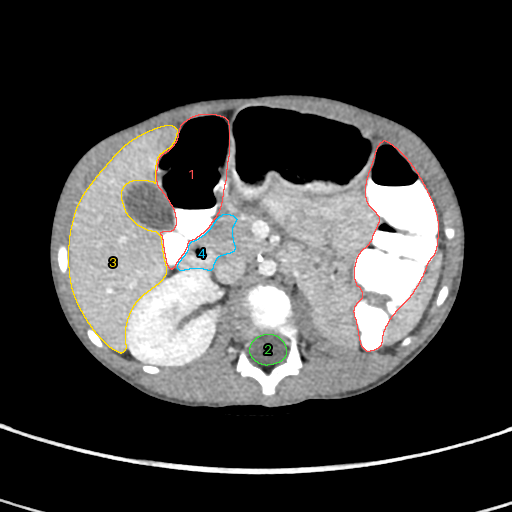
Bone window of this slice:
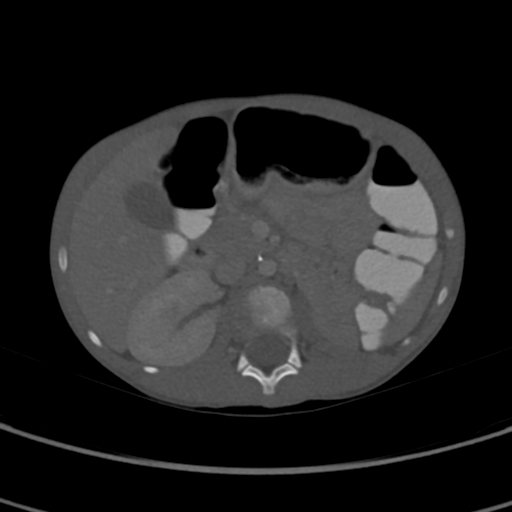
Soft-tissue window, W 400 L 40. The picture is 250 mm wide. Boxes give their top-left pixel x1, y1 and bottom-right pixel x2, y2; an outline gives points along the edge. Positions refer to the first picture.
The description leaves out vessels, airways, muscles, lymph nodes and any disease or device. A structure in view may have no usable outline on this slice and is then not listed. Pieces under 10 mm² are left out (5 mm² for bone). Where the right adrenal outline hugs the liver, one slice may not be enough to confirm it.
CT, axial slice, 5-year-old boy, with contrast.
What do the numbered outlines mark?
1: large bowel
2: vertebral canal
3: liver
4: duodenum
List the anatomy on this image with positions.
The liver is at outline [164, 125, 174, 126, 177, 133, 172, 145, 157, 158, 155, 183, 130, 181, 123, 187, 121, 199, 125, 211, 138, 225, 160, 235, 166, 274, 133, 306, 125, 327, 126, 348, 120, 353, 95, 333, 76, 302, 68, 267, 70, 229, 82, 195, 112, 157, 132, 139]. Gallbladder at x1=123 y1=181 x2=174 y2=230. The right kidney is at outline [189, 270, 204, 271, 219, 297, 189, 311, 177, 326, 181, 328, 198, 315, 219, 306, 219, 319, 207, 349, 194, 360, 179, 366, 155, 365, 138, 360, 127, 346, 127, 326, 136, 304, 169, 277]. Large bowel at outline [198, 114, 216, 114, 228, 120, 226, 180, 216, 217, 203, 233, 188, 242, 171, 269, 166, 263, 160, 232, 172, 230, 176, 218, 172, 206, 157, 185, 157, 163, 176, 141, 180, 125]; outline [383, 140, 407, 158, 425, 185, 437, 214, 438, 238, 435, 253, 418, 285, 385, 327, 381, 345, 366, 351, 360, 344, 353, 312, 362, 297, 354, 279, 354, 266, 379, 221, 366, 201, 365, 184, 376, 148]. Duodenum: outline [222, 214, 230, 214, 237, 219, 232, 228, 232, 236, 235, 245, 234, 251, 219, 256, 211, 270, 202, 268, 179, 270, 177, 264, 187, 251, 189, 243, 203, 235]. Stomach: outline [250, 103, 298, 107, 359, 124, 371, 133, 375, 141, 366, 172, 355, 185, 342, 191, 300, 191, 272, 178, 257, 198, 250, 201, 241, 198, 234, 191, 230, 175, 231, 118, 239, 107]. Pancreas: x1=234 y1=210 x2=264 y2=256. Vertebral canal at x1=249 y1=334 x2=286 y2=365. The small bowel is at outline [273, 179, 292, 190, 312, 195, 338, 194, 363, 180, 363, 198, 377, 221, 368, 242, 357, 252, 352, 265, 351, 276, 360, 292, 352, 307, 358, 351, 337, 345, 317, 329, 305, 296, 278, 264, 276, 252, 288, 235, 259, 200]. The spleen is at outline [438, 252, 442, 255, 439, 274, 435, 287, 421, 315, 414, 326, 403, 337, 394, 343, 388, 345, 384, 344, 383, 337, 389, 323, 414, 294, 425, 275, 428, 265]. Bone at x1=58 y1=247 x2=67 y2=271; x1=88 y1=330 x2=101 y2=346; x1=143 y1=365 x2=158 y2=373; outline [260, 285, 273, 286, 287, 296, 290, 313, 282, 325, 295, 330, 292, 336, 301, 362, 301, 367, 298, 369, 297, 374, 284, 376, 274, 387, 274, 392, 267, 395, 263, 393, 261, 384, 255, 378, 243, 376, 238, 371, 237, 365, 240, 356, 243, 353, 253, 366, 268, 376, 275, 368, 287, 361, 292, 340, 277, 327, 261, 326, 255, 323, 248, 296, 252, 290]; x1=404 y1=338 x2=410 y2=344; x1=436 y1=286 x2=447 y2=305; x1=446 y1=228 x2=453 y2=238. Body surface (skin) at outline [274, 96, 317, 96, 344, 102, 404, 126, 427, 145, 453, 187, 463, 220, 463, 267, 457, 294, 431, 340, 394, 375, 357, 395, 285, 407, 180, 407, 163, 403, 103, 365, 70, 326, 58, 300, 50, 265, 50, 236, 58, 199, 76, 163, 95, 144, 119, 130, 188, 104].